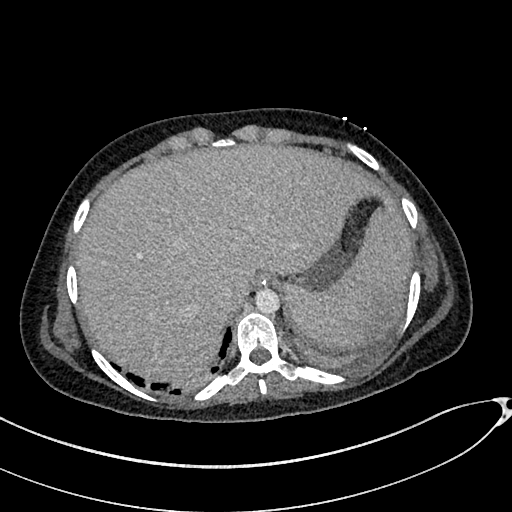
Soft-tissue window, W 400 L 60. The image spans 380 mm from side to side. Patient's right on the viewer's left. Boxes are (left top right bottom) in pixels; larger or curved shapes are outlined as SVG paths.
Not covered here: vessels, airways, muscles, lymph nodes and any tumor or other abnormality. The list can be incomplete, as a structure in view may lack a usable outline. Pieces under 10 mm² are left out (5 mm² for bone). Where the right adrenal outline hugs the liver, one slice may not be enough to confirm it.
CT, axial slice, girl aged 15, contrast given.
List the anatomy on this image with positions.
- Spinal canal: (250 347 269 364)
- Esophagus: (251 270 275 288)
- Liver: outline M240 143L307 148L360 166L379 179L395 198L407 224L411 243L380 200L371 196L358 200L348 210L337 241L310 267L299 273L283 275L265 268L252 272L242 306L225 327L215 359L201 384L183 388L171 382L151 381L114 363L95 345L79 298L74 259L76 239L94 200L128 170L185 148Z
- Spleen: outline M379 206L390 213L407 245L410 274L401 315L384 338L368 347L346 353L315 347L293 328L283 302L282 283L290 282L314 293L331 287L354 262L372 213Z
- Stomach: outline M338 242H342L349 246L355 254L345 269L330 284L321 289H310L299 284L295 280L298 275L309 270L319 262Z
- Bones: (66 266 77 302); outline M85 200L88 202L89 207L79 229L75 231L73 227L74 218L79 207Z; outline M93 350L99 353L121 376L137 390L143 392L153 399L150 400L136 395L115 382L98 365L92 354Z; outline M252 313L260 314L272 323L277 338V354L281 360L293 362L300 368H314L343 379L333 384H325L300 376L288 379L274 369L261 373L248 372L237 383L233 385L226 383L208 398L196 399L195 396L214 379L226 375L240 362L242 353L238 346L237 328L240 321Z with a hole M261 346L268 349L272 357L260 366L252 363L248 356L253 348Z; (213 140 233 146); (259 379 266 393); outline M349 145L355 146L369 154L376 161L378 165L377 169L371 167L360 159L349 147Z; (402 199 417 227); outline M416 272L419 276V296L415 311L407 325L404 327L407 318V306L411 277Z
- Skin surface: outline M254 108H293L343 118L374 136L418 178L449 223L465 259L471 289V322L461 346L448 358L405 381L347 405L317 413L247 423L180 422L133 417L83 403L51 387L35 370L24 349L20 309L26 282L48 224L73 179L107 144L146 124L190 114Z